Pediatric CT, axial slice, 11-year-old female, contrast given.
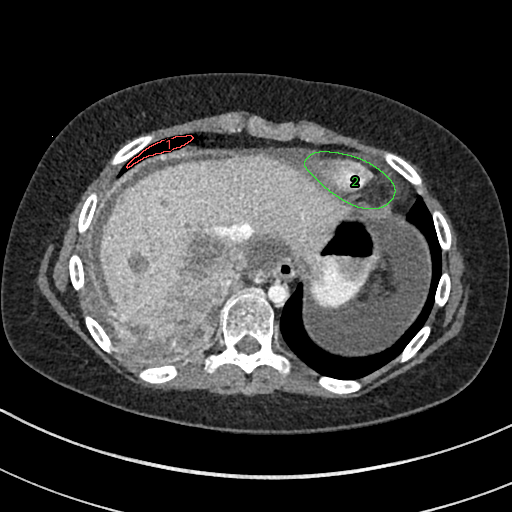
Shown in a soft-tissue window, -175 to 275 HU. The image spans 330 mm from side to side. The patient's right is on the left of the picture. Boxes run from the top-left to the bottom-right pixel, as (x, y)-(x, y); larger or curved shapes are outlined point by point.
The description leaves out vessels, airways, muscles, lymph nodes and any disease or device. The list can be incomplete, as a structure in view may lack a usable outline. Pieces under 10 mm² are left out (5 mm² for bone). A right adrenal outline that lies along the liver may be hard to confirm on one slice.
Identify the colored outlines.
1: right lung
2: heart
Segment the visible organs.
- Spinal canal: (238, 336)-(258, 353)
- Right lung: outline (186, 135) (191, 135) (193, 138) (184, 145) (174, 148) (170, 151) (164, 151) (161, 153) (149, 155) (131, 166) (127, 168) (126, 167) (127, 164) (134, 157) (149, 146) (167, 138)
- Left lung: outline (419, 197) (431, 215) (441, 251) (441, 273) (427, 318) (394, 358) (362, 377) (338, 379) (316, 371) (289, 347) (282, 335) (280, 317) (284, 305) (300, 285) (303, 327) (309, 338) (330, 354) (348, 358) (363, 357) (390, 347) (418, 317) (430, 291) (430, 247) (422, 232) (407, 219) (409, 210)
- Heart: outline (319, 151) (338, 152) (369, 162) (382, 171) (393, 183) (395, 189) (393, 198) (379, 208) (357, 207) (342, 200) (325, 188) (304, 166) (305, 159) (310, 154)
- Esophagus: (276, 261)-(294, 278)
- Right breast: outline (125, 92) (155, 92) (179, 96) (187, 106) (187, 116) (183, 121) (157, 125) (107, 151) (99, 151) (93, 146) (88, 136) (92, 117) (98, 107) (109, 97)
- Liver: outline (244, 156) (271, 158) (293, 168) (352, 211) (338, 216) (307, 262) (303, 262) (283, 239) (255, 231) (248, 222) (207, 227) (194, 238) (159, 316) (143, 326) (124, 319) (112, 302) (100, 262) (104, 228) (119, 197) (142, 178) (167, 166)
- Stomach: outline (345, 216) (362, 217) (373, 228) (381, 243) (380, 263) (351, 304) (334, 310) (323, 309) (316, 306) (308, 295) (307, 265) (315, 257) (336, 221)
- Skeleton: (69, 256)-(83, 288); outline (92, 195) (94, 195) (96, 198) (93, 215) (88, 226) (83, 231) (81, 231) (78, 228) (80, 212) (86, 200); outline (87, 318) (91, 318) (94, 320) (104, 331) (109, 339) (109, 350) (107, 351) (103, 349) (94, 339) (86, 324); outline (144, 137) (149, 137) (150, 139) (141, 149) (121, 162) (114, 162) (114, 158) (122, 148) (129, 143); (141, 366)-(175, 383); outline (243, 289) (257, 289) (263, 294) (273, 315) (271, 350) (287, 361) (287, 371) (283, 372) (270, 365) (261, 364) (247, 372) (233, 363) (224, 363) (210, 372) (205, 369) (206, 361) (212, 356) (219, 355) (227, 347) (222, 328) (223, 310) (232, 296) with a hole (244, 335) (251, 335) (260, 343) (261, 347) (257, 352) (246, 355) (236, 351) (234, 345); (320, 378)-(359, 393); outline (388, 155) (400, 158) (408, 164) (419, 177) (419, 182) (413, 183) (392, 167) (386, 159); outline (425, 327) (429, 329) (429, 333) (424, 342) (412, 356) (406, 360) (403, 360) (402, 354) (405, 348) (418, 332); (434, 212)-(451, 248); (436, 274)-(449, 305)
- Outer skin contour: outline (212, 72) (272, 74) (367, 90) (431, 118) (475, 156) (497, 194) (510, 238) (510, 295) (489, 356) (475, 377) (457, 394) (418, 413) (364, 427) (288, 435) (227, 433) (184, 427) (108, 407) (53, 383) (17, 355) (1, 329) (1, 259) (18, 206) (50, 144) (77, 115) (114, 92) (159, 78)